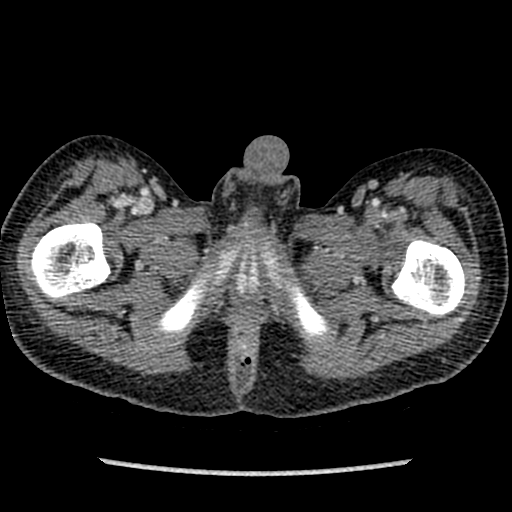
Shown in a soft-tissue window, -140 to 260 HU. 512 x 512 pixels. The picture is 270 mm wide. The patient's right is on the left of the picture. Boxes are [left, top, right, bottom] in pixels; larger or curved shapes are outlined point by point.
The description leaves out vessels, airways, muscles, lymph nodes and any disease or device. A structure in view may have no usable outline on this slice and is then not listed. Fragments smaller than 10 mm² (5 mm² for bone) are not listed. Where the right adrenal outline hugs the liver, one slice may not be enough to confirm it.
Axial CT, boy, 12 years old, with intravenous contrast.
Structures:
[{"structure": "right proximal femur", "location": ["outline 78,224 95,224 100,229 101,247 110,271 97,285 61,297 49,297 39,286 32,271 34,250 39,241 51,230"]},
{"structure": "left proximal femur", "location": ["outline 415,241 448,249 461,265 464,278 463,293 455,307 447,313 434,314 408,305 399,299 392,289 392,284 404,264 407,249"]},
{"structure": "other bones", "location": ["outline 194,286 197,286 195,288 196,290 201,291 197,294 199,297 195,300 195,307 188,322 180,330 168,331 162,329 163,326 161,324 161,320 166,312 172,308", "outline 296,288 314,311 323,320 325,330 320,334 315,333 311,335 309,332 306,331 301,323 300,318 298,316 297,304 294,300 294,298 296,297"]},
{"structure": "outer skin contour", "location": ["outline 88,135 111,136 135,146 195,197 208,194 253,141 270,136 285,146 290,169 303,198 310,204 326,201 358,171 388,156 419,148 451,152 467,161 481,175 495,198 510,246 510,297 487,344 453,377 386,401 334,413 296,419 248,413 188,417 145,409 70,385 33,364 14,338 1,300 0,230 1,219 41,163 64,144"]}]